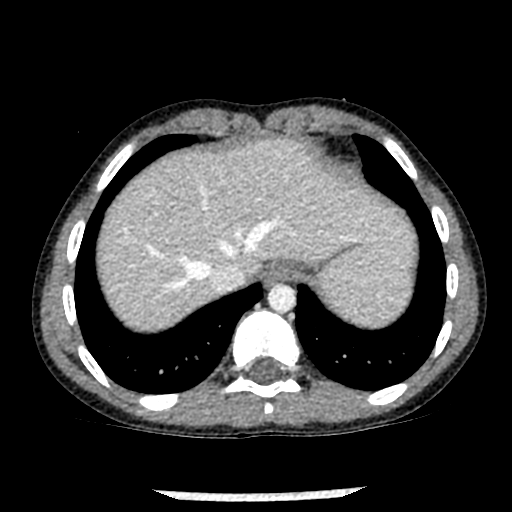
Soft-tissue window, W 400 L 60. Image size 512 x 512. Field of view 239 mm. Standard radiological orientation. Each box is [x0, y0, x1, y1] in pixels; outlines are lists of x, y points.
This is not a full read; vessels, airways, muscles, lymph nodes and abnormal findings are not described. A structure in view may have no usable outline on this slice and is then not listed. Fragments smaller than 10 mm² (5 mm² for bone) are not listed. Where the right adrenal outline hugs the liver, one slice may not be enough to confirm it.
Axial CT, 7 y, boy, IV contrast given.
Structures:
Spinal canal: [248, 360, 282, 383]
Right lung: outline 172,135 184,135 193,140 164,151 140,167 113,194 103,210 93,242 93,275 103,305 122,330 132,336 150,338 171,332 203,308 255,284 259,285 261,296 238,317 225,350 200,381 178,391 139,391 115,381 88,348 76,312 76,265 86,227 108,185 145,146
Left lung: outline 356,135 370,138 382,146 411,181 431,217 445,265 441,324 427,356 404,379 374,389 348,385 321,371 304,348 296,327 298,293 302,286 330,316 359,332 382,332 395,326 408,313 416,295 422,263 420,233 408,209 368,180
Esophagus: [262, 261, 284, 288]
Liver: outline 260,138 301,142 333,176 375,190 403,209 418,239 415,283 405,264 389,249 372,242 356,241 314,267 298,260 267,259 247,284 245,276 233,263 216,265 210,270 208,279 218,297 158,331 140,332 127,327 108,304 96,270 97,239 104,214 113,200 139,172 171,151 186,147 227,151 248,140
Spleen: outline 362,244 374,245 389,252 403,265 410,280 410,298 406,308 383,327 366,328 345,321 320,300 314,289 313,278 324,265 351,246
Skeleton: [62, 286, 75, 323]; [67, 222, 83, 261]; [78, 347, 107, 384]; outline 127,146 130,146 131,148 129,156 107,184 102,188 99,188 98,183 102,174 111,161; [140, 394, 176, 410]; outline 239,378 250,380 264,386 278,381 292,380 297,384 298,389 296,391 280,391 270,397 257,395 247,390 228,391 227,388; outline 259,311 267,311 278,315 291,328 298,350 297,358 292,366 290,367 269,355 258,355 245,365 237,366 234,359 234,339 237,329 247,317; outline 398,384 403,384 405,386 405,389 394,400 380,405 373,404 370,402 369,398 372,394; [386, 140, 415, 176]; [432, 207, 449, 240]; [436, 322, 451, 353]; [446, 265, 457, 296]
Outer skin contour: outline 310,97 345,100 387,119 424,156 461,207 479,249 486,287 483,326 461,368 433,398 408,415 379,427 333,435 202,438 152,433 123,426 76,398 54,377 38,350 32,325 32,293 48,234 88,168 126,127 170,104 197,99 263,104